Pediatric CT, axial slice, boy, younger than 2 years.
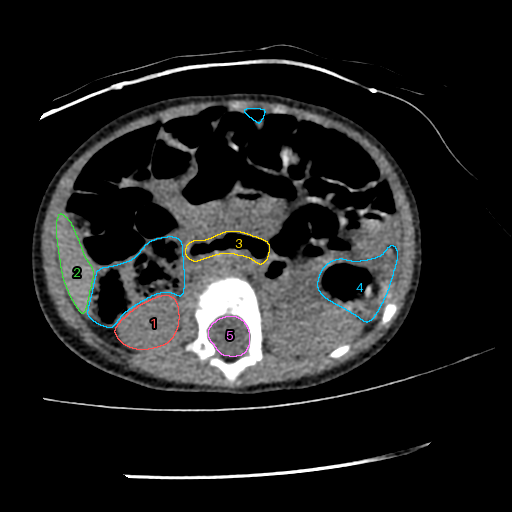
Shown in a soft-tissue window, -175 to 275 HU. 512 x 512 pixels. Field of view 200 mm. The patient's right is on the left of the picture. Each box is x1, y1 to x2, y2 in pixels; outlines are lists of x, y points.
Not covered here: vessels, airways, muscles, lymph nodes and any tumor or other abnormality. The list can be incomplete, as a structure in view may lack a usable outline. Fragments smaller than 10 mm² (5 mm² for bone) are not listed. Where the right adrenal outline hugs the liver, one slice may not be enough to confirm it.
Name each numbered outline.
1: right kidney
2: liver
3: duodenum
4: large intestine
5: spinal canal
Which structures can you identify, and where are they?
The spinal canal is at outline [225, 316, 236, 316, 240, 318, 244, 321, 248, 328, 249, 345, 246, 351, 241, 355, 229, 356, 221, 354, 208, 337, 208, 329, 211, 324, 217, 319]. The liver is at outline [60, 213, 71, 222, 83, 253, 93, 270, 87, 305, 83, 313, 78, 310, 71, 299, 62, 277, 56, 238, 56, 220]. Duodenum: outline [225, 231, 240, 231, 267, 241, 269, 244, 267, 259, 259, 264, 248, 257, 233, 253, 220, 253, 197, 261, 193, 261, 186, 256, 185, 248, 189, 242, 193, 240, 204, 240]. Small intestine: outline [214, 106, 237, 106, 257, 125, 263, 122, 269, 111, 307, 116, 334, 126, 357, 140, 374, 156, 389, 181, 398, 211, 399, 240, 371, 257, 353, 259, 336, 256, 327, 260, 315, 280, 316, 296, 297, 294, 277, 307, 271, 304, 256, 275, 257, 268, 270, 258, 271, 243, 243, 229, 225, 229, 186, 242, 176, 235, 160, 235, 146, 240, 128, 259, 93, 265, 74, 224, 62, 208, 66, 192, 85, 161, 103, 144, 123, 132]. Large intestine at outline [167, 236, 178, 238, 182, 244, 183, 293, 180, 296, 170, 292, 152, 295, 126, 311, 112, 327, 93, 321, 87, 310, 96, 271, 128, 261, 149, 241]; x1=244 y1=108 x2=265 y2=123; outline [390, 245, 395, 246, 397, 250, 395, 268, 383, 302, 371, 320, 363, 321, 325, 298, 318, 290, 319, 274, 330, 261, 339, 258, 352, 261, 374, 258, 382, 254]. Right kidney at outline [161, 295, 173, 297, 178, 306, 178, 326, 173, 337, 163, 345, 148, 349, 136, 349, 123, 344, 114, 332, 120, 320, 138, 305]. Left kidney at outline [302, 296, 323, 300, 352, 315, 362, 323, 361, 332, 348, 343, 324, 354, 289, 353, 279, 340, 278, 314, 286, 302]. Skeleton at outline [226, 278, 237, 278, 250, 286, 256, 298, 260, 317, 262, 357, 253, 365, 246, 366, 233, 380, 228, 379, 210, 361, 217, 358, 226, 364, 233, 364, 249, 355, 251, 335, 247, 324, 240, 316, 228, 310, 209, 324, 206, 336, 214, 348, 212, 355, 201, 359, 196, 352, 187, 348, 198, 337, 199, 325, 195, 314, 200, 307, 199, 297, 209, 285]; x1=331 y1=345 x2=348 y2=357; x1=383 y1=304 x2=396 y2=322. Outer skin contour at outline [232, 94, 279, 96, 324, 110, 360, 130, 387, 153, 405, 179, 419, 220, 421, 265, 411, 306, 395, 334, 372, 357, 336, 379, 305, 389, 259, 395, 174, 393, 111, 375, 67, 347, 50, 326, 40, 306, 32, 273, 32, 238, 44, 195, 66, 163, 121, 118, 141, 108, 176, 98].